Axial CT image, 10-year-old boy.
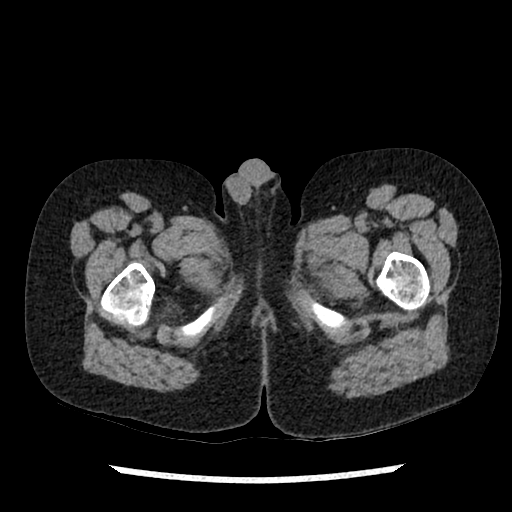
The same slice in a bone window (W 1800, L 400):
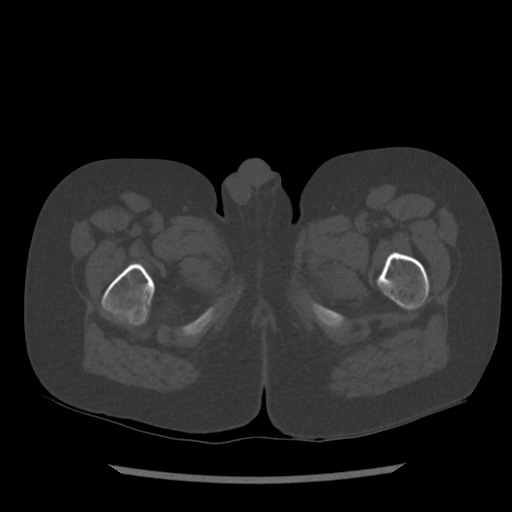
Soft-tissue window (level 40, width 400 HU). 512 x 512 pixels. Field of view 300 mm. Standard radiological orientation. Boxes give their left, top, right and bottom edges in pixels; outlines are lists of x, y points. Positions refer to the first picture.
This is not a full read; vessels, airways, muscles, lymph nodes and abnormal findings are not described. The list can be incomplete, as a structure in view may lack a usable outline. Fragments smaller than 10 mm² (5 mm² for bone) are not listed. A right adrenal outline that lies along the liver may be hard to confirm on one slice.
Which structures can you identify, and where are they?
Right proximal femur: outline (133, 263) (142, 265) (155, 285) (147, 316) (142, 323) (136, 325) (131, 325) (114, 316) (102, 305) (102, 298) (107, 287) (125, 268). Gonad (testis) at outline (234, 176) (243, 179) (248, 184) (250, 189) (250, 196) (248, 200) (242, 204) (234, 200) (226, 185) (229, 178). Left proximal femur: outline (391, 252) (399, 252) (416, 259) (425, 270) (429, 290) (425, 300) (418, 307) (412, 309) (402, 307) (387, 296) (377, 284) (377, 278) (386, 258). Other bones at outline (210, 309) (212, 311) (211, 316) (199, 331) (194, 334) (187, 334) (184, 331) (185, 326) (194, 322); outline (317, 304) (340, 315) (342, 318) (341, 322) (336, 326) (331, 326) (324, 323) (314, 310) (314, 306). Skin surface at outline (383, 148) (423, 150) (452, 164) (479, 194) (495, 231) (501, 264) (497, 335) (481, 375) (461, 401) (374, 433) (340, 439) (305, 440) (283, 433) (264, 415) (226, 431) (206, 434) (172, 431) (80, 409) (59, 399) (42, 383) (32, 366) (26, 343) (24, 293) (28, 255) (45, 202) (71, 173) (102, 160) (143, 158) (183, 164) (212, 183) (219, 184) (244, 163) (256, 160) (267, 165) (286, 192) (295, 198) (328, 161) (345, 154).